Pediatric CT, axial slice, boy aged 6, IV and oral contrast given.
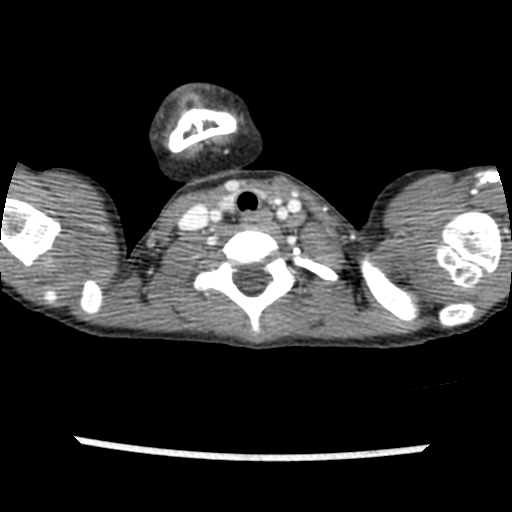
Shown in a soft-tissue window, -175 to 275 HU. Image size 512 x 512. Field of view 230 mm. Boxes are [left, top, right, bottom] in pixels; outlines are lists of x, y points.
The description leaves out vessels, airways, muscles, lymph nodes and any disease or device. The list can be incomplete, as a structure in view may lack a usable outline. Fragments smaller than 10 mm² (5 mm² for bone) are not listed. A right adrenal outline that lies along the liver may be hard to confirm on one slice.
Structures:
| Organ or tissue | Where |
|---|---|
| Spinal canal | outline 248,265 256,266 265,273 267,279 266,286 262,291 258,293 245,293 237,285 236,277 238,272 243,267 |
| Esophagus | [241, 210, 271, 227] |
| Bones | outline 8,198 29,204 59,224 60,230 54,237 51,247 40,253 29,265 26,265 15,256 1,242 2,224; [46, 291, 55, 300]; outline 89,280 93,281 97,285 101,295 100,304 97,310 94,312 86,311 81,305 84,284; outline 193,109 226,114 233,120 234,127 231,131 225,133 215,133 196,140 175,152 170,146 172,134 179,127 180,121 183,117; outline 278,258 283,260 285,266 290,271 293,282 283,295 260,312 258,330 256,331 252,327 248,314 223,292 213,288 198,289 194,285 196,278 201,273 216,270 224,262 233,262 230,266 234,270 231,273 232,282 245,296 257,297 264,292 273,280 272,275 265,268 266,266; outline 253,229 269,235 275,241 277,247 259,261 241,263 230,259 223,251 224,246 238,232; [294, 258, 337, 280]; outline 364,261 367,261 372,266 377,268 393,285 409,296 411,303 415,308 414,317 410,320 401,319 385,308 376,299 363,274 362,266; outline 468,212 486,214 494,221 499,232 501,246 496,267 489,272 480,265 482,274 478,280 470,287 464,287 454,282 450,273 439,264 436,256 439,247 448,245 443,238 446,226 457,216; outline 453,304 470,304 474,308 472,315 466,321 455,323 452,325 447,325 443,323 440,319 440,313 445,308 |
| Skin surface | outline 191,82 208,82 235,93 255,122 264,163 303,182 352,219 364,216 381,191 407,173 469,167 491,170 498,178 510,207 510,299 494,315 468,331 412,346 256,349 193,341 91,335 39,314 3,292 0,274 1,205 17,173 27,168 66,168 83,173 109,194 126,230 132,235 141,233 157,216 170,192 169,182 150,144 152,119 162,100 172,90 |